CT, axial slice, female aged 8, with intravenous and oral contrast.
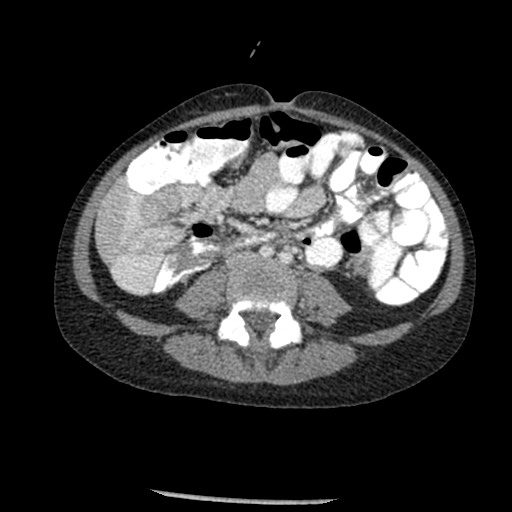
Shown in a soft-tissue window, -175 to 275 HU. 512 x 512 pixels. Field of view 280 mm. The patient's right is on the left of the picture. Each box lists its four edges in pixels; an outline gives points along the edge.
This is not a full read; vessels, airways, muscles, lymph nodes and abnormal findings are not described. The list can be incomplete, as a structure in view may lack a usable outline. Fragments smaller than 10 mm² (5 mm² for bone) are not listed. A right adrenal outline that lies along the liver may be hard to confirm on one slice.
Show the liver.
At left=95, top=175, right=130, bottom=262; about 6.6 cm² on this slice.
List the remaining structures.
Small intestine: outline (273, 109) (292, 110) (357, 130) (395, 151) (424, 179) (443, 215) (448, 241) (438, 274) (416, 297) (401, 305) (391, 305) (373, 294) (370, 286) (372, 258) (357, 231) (350, 229) (341, 235) (342, 252) (338, 262) (331, 268) (321, 269) (306, 262) (300, 253) (299, 239) (290, 229) (263, 219) (237, 219) (218, 227) (204, 221) (194, 223) (162, 258) (152, 289) (146, 294) (127, 291) (114, 281) (110, 268) (130, 241) (139, 198) (172, 185) (225, 187) (235, 184) (255, 158) (260, 116); about 94.6 cm² on this slice
Large intestine: outline (244, 116) (254, 121) (247, 157) (242, 165) (212, 183) (168, 183) (157, 189) (142, 190) (130, 179) (135, 159) (164, 134); outline (197, 223) (207, 223) (225, 232) (229, 236) (229, 240) (233, 242) (232, 246) (207, 264) (179, 279) (167, 289) (158, 291) (156, 289) (156, 282) (163, 261) (175, 248) (186, 240) (189, 229); outline (347, 230) (354, 230) (358, 232) (361, 237) (362, 246) (368, 251) (373, 262) (368, 277) (366, 279) (357, 276) (353, 272) (351, 265) (344, 254) (340, 238) (343, 232); about 28.8 cm² on this slice
Skeleton: outline (243, 300) (248, 301) (250, 303) (253, 302) (251, 307) (239, 310) (237, 312) (242, 318) (244, 322) (243, 327) (248, 334) (248, 340) (246, 345) (241, 345) (235, 340) (231, 340) (228, 338) (221, 338) (218, 333) (222, 321) (230, 314) (233, 309) (233, 306); left=269, top=302, right=300, bottom=347
Outer skin contour: outline (229, 84) (254, 85) (278, 100) (314, 91) (347, 98) (402, 133) (445, 176) (470, 227) (475, 252) (475, 291) (467, 333) (458, 350) (436, 372) (405, 390) (370, 403) (335, 408) (266, 408) (166, 395) (127, 385) (90, 364) (65, 340) (54, 309) (54, 272) (65, 220) (83, 185) (102, 161) (138, 130) (192, 96)